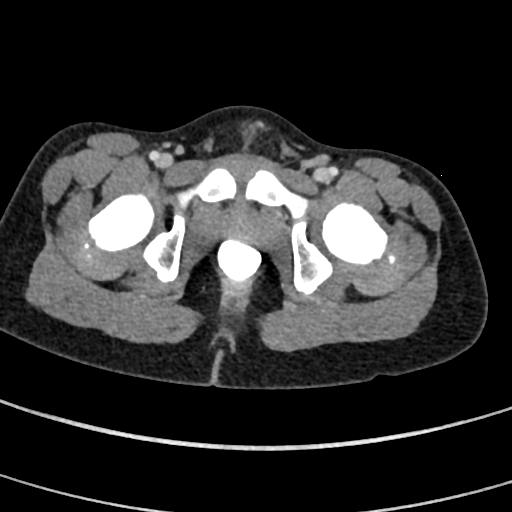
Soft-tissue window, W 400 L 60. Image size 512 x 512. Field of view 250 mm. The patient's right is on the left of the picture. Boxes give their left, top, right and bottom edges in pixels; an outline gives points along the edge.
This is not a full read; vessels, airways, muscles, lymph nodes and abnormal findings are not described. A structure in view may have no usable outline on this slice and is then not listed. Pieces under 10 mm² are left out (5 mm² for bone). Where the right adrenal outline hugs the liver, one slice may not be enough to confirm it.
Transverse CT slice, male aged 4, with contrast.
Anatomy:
The right proximal femur is at outline (134, 193) (143, 196) (152, 208) (153, 223) (150, 230) (143, 238) (123, 249) (104, 250) (99, 248) (89, 230) (90, 220) (115, 199). Rectum: left=217, top=240, right=261, bottom=279. Prostate at left=226, top=204, right=258, bottom=234. Left proximal femur at outline (345, 202) (359, 207) (385, 233) (386, 241) (383, 254) (378, 259) (368, 263) (353, 263) (338, 256) (326, 245) (322, 236) (322, 223) (334, 208); left=388, top=255, right=394, bottom=263. Other bones: outline (176, 215) (181, 216) (184, 220) (184, 233) (179, 254) (178, 272) (174, 279) (163, 282) (158, 278) (157, 272) (146, 261) (143, 254) (150, 242) (159, 234) (162, 232) (169, 232) (172, 229) (174, 217); outline (217, 168) (222, 168) (226, 170) (234, 179) (236, 189) (233, 197) (227, 197) (215, 202) (209, 202) (203, 200) (198, 194) (195, 193) (184, 205) (182, 205) (179, 196) (181, 194) (195, 189) (212, 171); outline (260, 170) (265, 170) (271, 173) (289, 192) (306, 201) (307, 205) (301, 217) (295, 218) (292, 215) (290, 209) (284, 203) (277, 206) (270, 206) (256, 199) (248, 199) (246, 197) (246, 188) (248, 182) (256, 174) (256, 172); outline (300, 221) (305, 222) (306, 240) (315, 246) (331, 264) (332, 268) (331, 273) (309, 294) (299, 291) (294, 285) (294, 254) (291, 234) (294, 225). Outer skin contour: outline (243, 105) (275, 112) (327, 144) (380, 150) (407, 158) (427, 169) (446, 187) (467, 224) (487, 288) (485, 323) (466, 350) (434, 367) (382, 377) (355, 387) (251, 393) (174, 387) (109, 375) (62, 361) (1, 335) (1, 207) (35, 153) (52, 135) (73, 124) (89, 121) (162, 130) (219, 108).